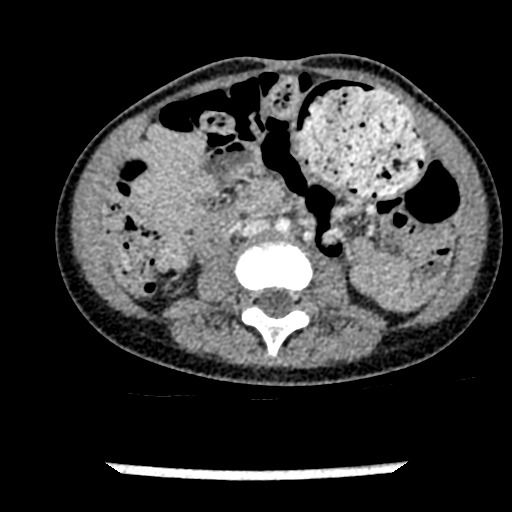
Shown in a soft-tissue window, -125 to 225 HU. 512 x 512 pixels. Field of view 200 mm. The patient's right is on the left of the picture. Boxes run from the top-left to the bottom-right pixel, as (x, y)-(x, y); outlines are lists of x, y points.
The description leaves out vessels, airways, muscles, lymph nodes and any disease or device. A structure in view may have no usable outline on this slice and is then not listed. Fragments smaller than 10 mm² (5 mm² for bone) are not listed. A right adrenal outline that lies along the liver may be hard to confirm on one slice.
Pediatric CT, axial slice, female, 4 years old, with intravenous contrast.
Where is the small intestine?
Outline (152, 123) (170, 134) (198, 140) (208, 149) (233, 143) (253, 145) (270, 132) (287, 132) (307, 181) (303, 211) (286, 207) (245, 213) (235, 227) (221, 234) (187, 265) (162, 272) (158, 268) (158, 259) (166, 245) (167, 234) (161, 226) (141, 216) (131, 206) (134, 186) (151, 165) (142, 155) (129, 152) (144, 139); outline (397, 196) (402, 198) (405, 214) (418, 224) (434, 227) (446, 224) (458, 214) (460, 218) (455, 250) (443, 281) (420, 307) (406, 312) (392, 311) (368, 297) (354, 285) (350, 276) (351, 241) (357, 236) (378, 241) (379, 223) (374, 205).
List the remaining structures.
Large intestine: outline (134, 156) (143, 158) (149, 167) (133, 185) (129, 207) (138, 217) (160, 228) (165, 235) (154, 268) (158, 287) (148, 297) (134, 295) (119, 281) (108, 257) (103, 233) (103, 205) (111, 180) (119, 164); outline (262, 71) (304, 71) (317, 78) (349, 78) (376, 84) (394, 93) (412, 111) (430, 149) (459, 183) (461, 203) (458, 210) (442, 223) (426, 225) (406, 213) (401, 195) (367, 201) (341, 193) (332, 210) (331, 220) (343, 234) (344, 249) (338, 257) (328, 258) (316, 249) (313, 242) (312, 220) (305, 209) (309, 181) (296, 155) (290, 131) (270, 130) (253, 143) (234, 141) (209, 147) (196, 137) (165, 129) (156, 120) (158, 108) (166, 102) (187, 98)
Skeleton: outline (278, 244) (294, 246) (304, 255) (311, 269) (311, 276) (307, 284) (300, 289) (278, 286) (260, 289) (245, 287) (236, 274) (236, 267) (241, 256) (254, 247); outline (250, 308) (257, 308) (271, 318) (281, 318) (291, 312) (300, 311) (306, 316) (307, 322) (302, 327) (290, 332) (281, 342) (275, 353) (271, 353) (268, 350) (266, 341) (260, 331) (253, 325) (246, 323) (242, 318) (245, 311)
Outer skin contour: outline (325, 54) (370, 59) (400, 73) (449, 114) (483, 156) (499, 199) (502, 248) (491, 291) (472, 322) (449, 345) (415, 365) (372, 378) (310, 387) (245, 385) (191, 375) (138, 357) (104, 337) (72, 300) (56, 254) (55, 226) (60, 196) (84, 148) (125, 109) (208, 64) (234, 58) (285, 61)